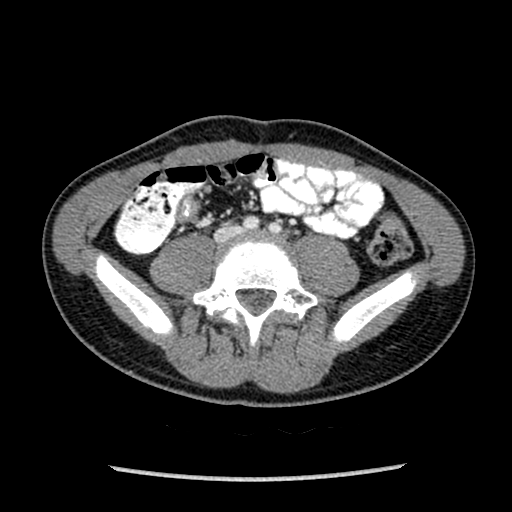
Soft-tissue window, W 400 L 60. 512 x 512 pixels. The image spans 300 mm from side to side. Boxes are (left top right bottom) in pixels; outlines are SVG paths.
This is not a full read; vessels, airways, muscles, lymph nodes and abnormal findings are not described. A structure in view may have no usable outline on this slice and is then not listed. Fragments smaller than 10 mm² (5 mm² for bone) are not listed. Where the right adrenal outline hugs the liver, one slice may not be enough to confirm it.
Axial CT, 12 y, male, with intravenous and oral contrast.
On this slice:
Large intestine: outline M197 164L206 167L205 185L202 189L185 193L180 198L173 226L164 240L148 253L125 252L115 237L114 227L131 190L156 169Z; (366 208 413 267); 23.0 cm²
Small intestine: (176 193 201 223); outline M256 152L294 164L361 174L383 188L384 203L360 231L341 240L313 230L295 215L264 213L260 207L259 190L246 175H238L223 187L210 180L207 164L234 162L241 156Z; 30.8 cm²
Bones: outline M101 255L114 269L161 309L171 324L167 333H157L150 327L145 326L102 282L96 272L97 259Z; outline M248 241L273 243L282 250L295 268L299 284L317 300L305 310L301 318L296 312L283 309L271 311L262 322L253 344L244 316L239 311H236L235 323L223 317L224 309L209 314L205 305L193 300L195 293L212 285L216 269L230 249Z with a hole M248 287L273 289L277 294L273 304L256 317L241 306L235 296L237 289Z; outline M407 272L411 274V279L415 281L410 293L375 315L349 339L338 341L335 338L334 328L348 310Z
Skin surface: outline M223 114L257 119L295 118L328 124L352 134L413 170L457 207L473 241V283L465 311L454 332L422 365L388 385L334 401L292 407L225 405L171 393L130 377L95 355L70 330L54 303L42 262L44 225L58 196L82 173L109 158L190 120Z